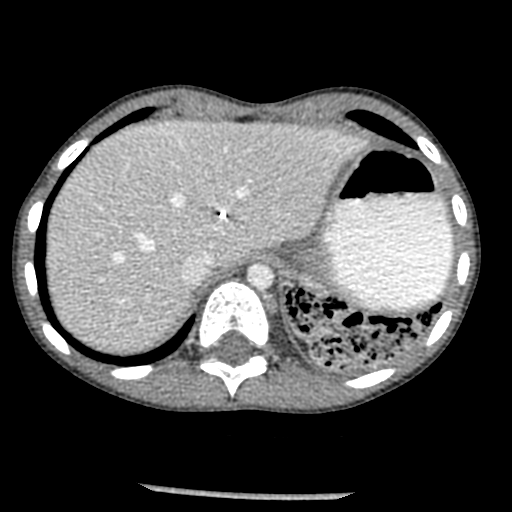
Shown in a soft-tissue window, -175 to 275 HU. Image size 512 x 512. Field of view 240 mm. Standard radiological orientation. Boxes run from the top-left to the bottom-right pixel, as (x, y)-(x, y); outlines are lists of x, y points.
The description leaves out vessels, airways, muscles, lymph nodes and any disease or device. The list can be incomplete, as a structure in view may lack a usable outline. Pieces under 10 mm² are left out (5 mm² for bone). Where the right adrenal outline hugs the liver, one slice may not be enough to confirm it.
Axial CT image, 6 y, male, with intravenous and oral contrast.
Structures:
[{"structure": "spinal canal", "location": ["(215, 330)-(248, 366)"]},
{"structure": "right lung", "location": ["outline (68, 170) (51, 202) (45, 223) (45, 284) (49, 304) (58, 324) (72, 338) (85, 347) (101, 354) (124, 358) (145, 354) (158, 348) (170, 340) (191, 319) (191, 325) (185, 337) (167, 355) (139, 365) (121, 365) (95, 359) (70, 343) (49, 319) (40, 298) (34, 264) (36, 234) (44, 206) (62, 175)", "outline (142, 109) (148, 109) (150, 110) (150, 112) (145, 117) (136, 121) (132, 121) (99, 138) (99, 136) (111, 126) (133, 112)"]},
{"structure": "left lung", "location": ["outline (354, 110) (364, 110) (371, 112) (388, 120) (404, 132) (414, 142) (415, 146) (411, 147) (405, 145) (398, 141) (376, 133) (361, 125) (348, 116) (348, 113)"]},
{"structure": "liver", "location": ["outline (160, 120) (276, 121) (351, 132) (365, 137) (368, 142) (334, 174) (310, 232) (289, 237) (239, 259) (220, 262) (197, 286) (179, 319) (161, 340) (134, 353) (106, 353) (77, 338) (56, 312) (49, 290) (46, 261) (50, 216) (66, 180) (91, 149) (119, 130)"]},
{"structure": "stomach", "location": ["outline (380, 145) (401, 150) (429, 166) (451, 219) (454, 261) (449, 284) (433, 304) (414, 313) (391, 314) (354, 305) (292, 259) (285, 249) (288, 244) (301, 242) (315, 232) (334, 184) (346, 164) (367, 148)"]},
{"structure": "large intestine", "location": ["outline (287, 263) (302, 268) (348, 305) (375, 314) (411, 316) (429, 309) (446, 296) (448, 299) (428, 333) (399, 359) (360, 373) (328, 373) (313, 363) (308, 345) (295, 336) (288, 325) (280, 294) (280, 277)"]},
{"structure": "bones", "location": ["(24, 262)-(36, 295)", "(27, 201)-(42, 232)", "(42, 323)-(69, 353)", "(57, 140)-(87, 169)", "(112, 366)-(151, 379)", "outline (230, 281) (248, 288) (261, 303) (268, 329) (267, 339) (260, 346) (233, 327) (224, 332) (215, 343) (206, 347) (200, 343) (200, 326) (206, 304) (217, 288)", "outline (254, 356) (263, 357) (266, 362) (265, 371) (259, 375) (247, 377) (242, 380) (237, 386) (233, 395) (229, 392) (227, 386) (221, 377) (218, 375) (210, 374) (200, 367) (200, 365) (204, 362) (213, 359) (234, 368) (243, 365)", "outline (381, 369) (392, 369) (394, 371) (389, 377) (372, 386) (355, 388) (346, 384) (346, 382) (350, 380) (353, 380) (360, 376)", "(417, 136)-(440, 163)", "(426, 310)-(451, 345)", "(451, 194)-(466, 225)", "(457, 252)-(469, 284)"]},
{"structure": "skin surface", "location": ["outline (175, 84) (198, 86) (256, 102) (281, 100) (323, 88) (361, 88) (393, 100) (427, 127) (453, 162) (473, 203) (479, 230) (480, 263) (473, 294) (457, 330) (426, 368) (378, 397) (337, 411) (181, 412) (140, 405) (99, 389) (67, 370) (40, 346) (24, 320) (12, 278) (14, 229) (26, 197) (60, 147) (97, 113) (135, 92)"]}]